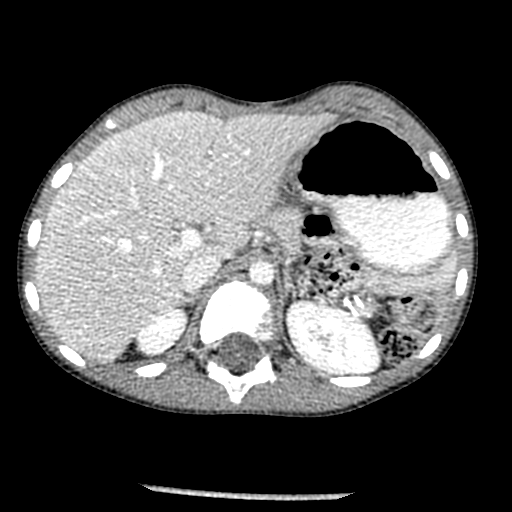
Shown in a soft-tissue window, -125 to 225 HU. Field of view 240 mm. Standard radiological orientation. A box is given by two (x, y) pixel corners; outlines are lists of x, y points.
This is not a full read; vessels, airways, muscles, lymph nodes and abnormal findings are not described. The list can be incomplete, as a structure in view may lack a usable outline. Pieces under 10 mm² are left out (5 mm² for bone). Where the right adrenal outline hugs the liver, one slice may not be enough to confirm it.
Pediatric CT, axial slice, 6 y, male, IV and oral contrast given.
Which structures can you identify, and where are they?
- Vertebral canal: outline (237, 332) (243, 332) (251, 337) (257, 344) (261, 353) (259, 359) (250, 368) (241, 372) (232, 370) (223, 362) (219, 349) (220, 340) (224, 335)
- Liver: outline (177, 110) (202, 112) (218, 119) (242, 114) (337, 115) (313, 133) (286, 161) (277, 182) (275, 200) (251, 222) (249, 237) (235, 252) (229, 256) (201, 253) (186, 262) (182, 282) (196, 296) (195, 301) (152, 312) (138, 324) (131, 339) (112, 361) (97, 365) (57, 336) (40, 306) (35, 272) (44, 221) (55, 195) (100, 142) (130, 126)
- Stomach: outline (356, 113) (380, 118) (406, 135) (424, 156) (443, 190) (453, 221) (453, 242) (444, 262) (430, 273) (399, 276) (374, 267) (351, 248) (324, 206) (298, 196) (282, 183) (288, 164) (305, 145) (329, 125)
- Pancreas: outline (291, 203) (301, 208) (301, 219) (297, 233) (296, 247) (293, 253) (270, 229) (261, 223) (262, 219) (274, 209) (285, 204)
- Small bowel: outline (456, 245) (457, 262) (444, 308) (433, 295) (422, 291) (377, 294) (366, 288) (367, 266) (382, 274) (395, 278) (412, 279) (426, 277) (443, 268)
- Large bowel: outline (308, 210) (326, 213) (343, 242) (362, 263) (364, 280) (357, 293) (330, 303) (298, 296) (298, 250) (302, 224); outline (413, 293) (427, 294) (432, 297) (443, 312) (442, 318) (424, 343) (411, 356) (397, 365) (392, 365) (384, 359) (378, 342) (379, 331) (393, 321) (390, 311) (394, 298)
- Left adrenal: (282, 268)-(295, 303)
- Right kidney: outline (170, 308) (181, 308) (186, 313) (186, 324) (181, 335) (167, 350) (162, 353) (143, 353) (138, 349) (136, 344) (136, 333) (138, 328) (155, 314)
- Left kidney: outline (299, 301) (331, 306) (362, 321) (373, 336) (379, 351) (380, 362) (377, 367) (365, 374) (339, 374) (325, 372) (309, 364) (295, 347) (287, 326) (287, 310) (291, 304)
- Bone: (25, 282)-(38, 310); (27, 219)-(41, 246); (51, 163)-(72, 187); (59, 345)-(84, 366); (136, 363)-(165, 377); outline (234, 280) (244, 282) (255, 288) (265, 297) (269, 308) (262, 317) (265, 320) (270, 319) (266, 327) (271, 333) (267, 338) (256, 339) (245, 332) (232, 331) (207, 344) (201, 339) (200, 326) (208, 301) (220, 286); outline (265, 356) (267, 356) (269, 359) (271, 370) (275, 379) (273, 381) (267, 380) (262, 383) (252, 385) (241, 397) (238, 403) (230, 399) (227, 390) (221, 383) (208, 375) (208, 364) (210, 362) (213, 362) (218, 367) (222, 367) (227, 370) (231, 375) (240, 377) (254, 370) (256, 364); (330, 376)-(369, 387); (417, 334)-(440, 358); (429, 152)-(450, 178); (455, 268)-(467, 295); (456, 213)-(468, 237)
- Body surface (skin): outline (338, 81) (370, 84) (407, 106) (446, 150) (471, 204) (477, 231) (477, 274) (473, 297) (456, 338) (429, 371) (381, 399) (336, 415) (191, 415) (152, 409) (110, 395) (69, 374) (46, 354) (24, 317) (18, 296) (16, 261) (20, 229) (30, 201) (50, 167) (100, 114) (129, 96) (165, 84) (191, 84) (242, 99) (273, 100)